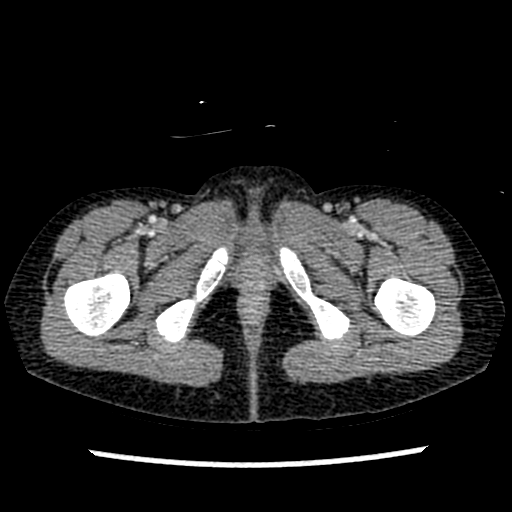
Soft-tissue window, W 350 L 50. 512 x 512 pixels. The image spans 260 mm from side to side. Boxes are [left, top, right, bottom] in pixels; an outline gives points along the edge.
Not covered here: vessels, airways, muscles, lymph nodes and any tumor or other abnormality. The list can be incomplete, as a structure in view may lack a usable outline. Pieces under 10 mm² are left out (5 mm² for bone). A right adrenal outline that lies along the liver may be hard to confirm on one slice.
Pediatric CT, axial slice, 9 y, female, with intravenous and oral contrast.
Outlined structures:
Rectum at [239, 292, 266, 322]; about 1.8 cm² on this slice. Right proximal femur: outline 111,274 121,274 125,278 129,289 129,302 117,320 107,330 97,335 84,333 74,323 67,310 66,293 70,286 78,282 94,280; about 7.6 cm² on this slice. Left proximal femur: outline 390,278 398,278 419,285 433,296 435,303 433,317 428,326 420,333 406,335 399,332 386,321 375,303 374,297 382,283; about 6.6 cm² on this slice. Other bones at outline 220,248 225,250 227,261 223,265 224,270 218,282 203,298 195,302 183,336 177,341 167,340 157,329 157,318 168,308 182,300 196,299 196,288 202,272 212,258 214,252; outline 282,248 291,251 299,261 307,276 311,293 315,297 337,308 349,320 347,330 341,337 329,339 323,335 310,305 296,291 284,272 280,258 280,251. Outer skin contour at outline 245,165 287,168 318,188 357,184 405,188 443,206 479,250 501,295 501,325 484,367 459,385 384,412 320,421 247,425 180,421 123,409 51,385 28,369 12,332 5,296 22,256 53,215 70,202 93,192 130,187 184,192 219,172.